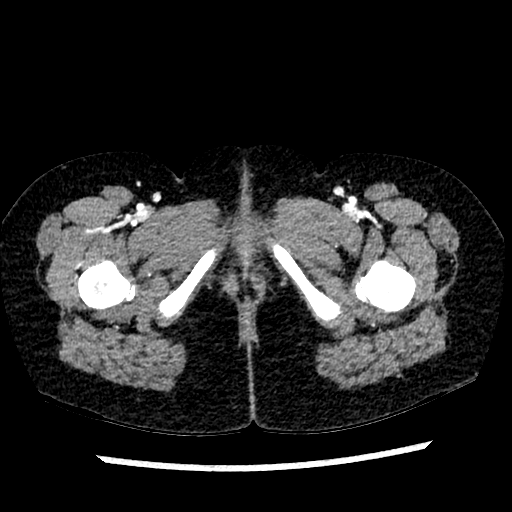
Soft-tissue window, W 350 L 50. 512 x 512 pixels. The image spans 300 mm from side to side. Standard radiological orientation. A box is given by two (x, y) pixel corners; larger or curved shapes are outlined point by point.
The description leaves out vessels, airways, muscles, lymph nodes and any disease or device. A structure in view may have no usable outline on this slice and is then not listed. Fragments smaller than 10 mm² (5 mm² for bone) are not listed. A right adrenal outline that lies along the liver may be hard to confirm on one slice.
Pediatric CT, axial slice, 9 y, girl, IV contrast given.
Anatomy:
Right proximal femur: (79, 261)-(134, 307)
Left proximal femur: (356, 261)-(414, 310)
Other bones: outline (210, 250) (213, 250) (214, 258) (209, 267) (194, 286) (184, 304) (174, 314) (170, 316) (164, 315) (159, 309) (159, 305) (162, 300) (165, 299) (179, 287) (201, 257); outline (276, 244) (282, 247) (291, 256) (306, 279) (318, 291) (339, 306) (339, 313) (335, 317) (325, 320) (316, 314) (305, 294) (274, 255) (273, 247)
Skin surface: outline (260, 144) (285, 146) (318, 163) (363, 152) (413, 158) (450, 173) (479, 200) (501, 234) (503, 276) (491, 337) (474, 377) (456, 389) (431, 397) (391, 417) (323, 433) (277, 433) (256, 427) (219, 435) (158, 433) (113, 423) (56, 401) (42, 392) (22, 358) (1, 298) (1, 220) (21, 194) (52, 168) (91, 154) (139, 152) (177, 170) (211, 148)